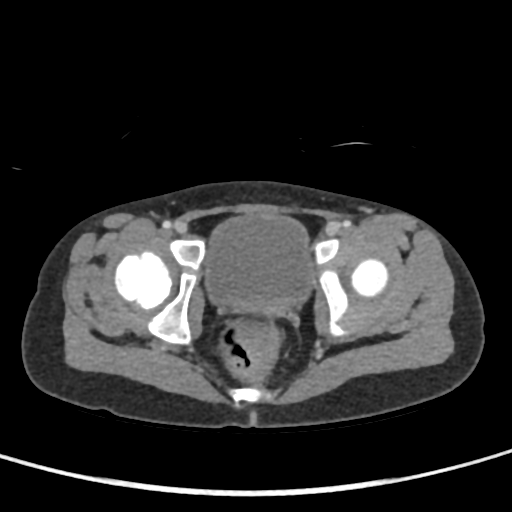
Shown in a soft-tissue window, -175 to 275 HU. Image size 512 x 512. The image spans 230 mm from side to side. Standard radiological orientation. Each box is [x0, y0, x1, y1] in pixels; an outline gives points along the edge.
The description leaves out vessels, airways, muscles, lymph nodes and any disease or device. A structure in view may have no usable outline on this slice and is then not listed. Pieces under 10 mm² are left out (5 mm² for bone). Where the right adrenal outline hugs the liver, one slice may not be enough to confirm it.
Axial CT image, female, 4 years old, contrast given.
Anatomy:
- Right femoral head: outline 134,252 147,252 157,256 163,262 169,274 169,291 165,298 154,307 142,307 133,303 126,299 116,287 115,274 120,261; 5.0 cm²
- Urinary bladder: outline 252,214 287,216 305,228 310,243 313,283 304,297 228,303 211,298 204,280 210,235 221,222; 17.3 cm²
- Rectum: outline 243,314 269,317 277,324 280,333 280,350 275,366 266,379 257,383 245,383 234,377 225,366 217,349 218,339 224,328 234,317; 7.1 cm²
- Left femoral head: outline 367,258 377,258 382,261 385,264 389,275 387,284 383,290 374,296 367,296 359,293 355,290 350,281 352,272 361,262; 2.4 cm²
- Other bones: outline 183,273 195,276 186,312 189,329 189,341 187,343 173,343 152,333 148,328 148,324 177,297 180,292 180,281; outline 176,240 199,240 203,242 204,254 196,269 188,265 182,265 175,258 170,249 170,244; [233, 389, 260, 401]; [316, 240, 338, 263]; outline 327,270 332,271 336,274 339,284 347,299 347,306 344,312 335,322 344,332 339,335 332,333 330,329 330,307 320,281 322,274
- Skin surface: outline 240,180 285,182 364,198 408,212 436,229 464,261 481,299 483,346 469,376 459,386 435,399 372,417 303,427 215,431 177,430 133,423 107,413 69,405 37,387 24,366 22,329 42,265 58,240 87,217 119,204 200,184